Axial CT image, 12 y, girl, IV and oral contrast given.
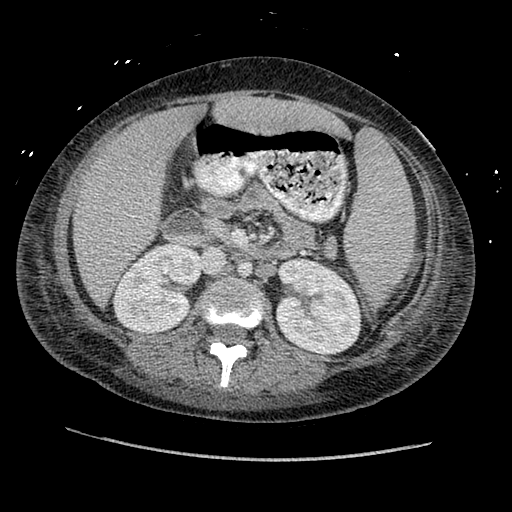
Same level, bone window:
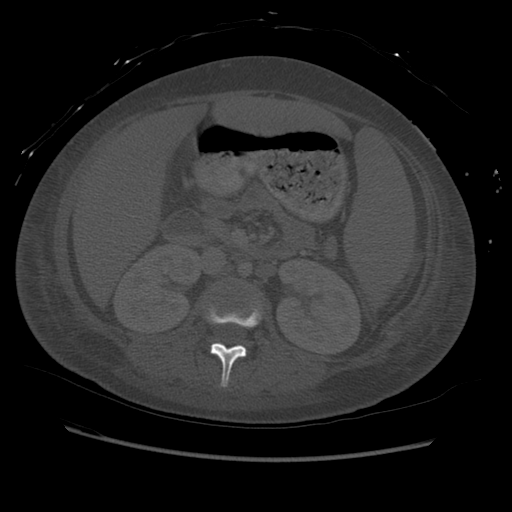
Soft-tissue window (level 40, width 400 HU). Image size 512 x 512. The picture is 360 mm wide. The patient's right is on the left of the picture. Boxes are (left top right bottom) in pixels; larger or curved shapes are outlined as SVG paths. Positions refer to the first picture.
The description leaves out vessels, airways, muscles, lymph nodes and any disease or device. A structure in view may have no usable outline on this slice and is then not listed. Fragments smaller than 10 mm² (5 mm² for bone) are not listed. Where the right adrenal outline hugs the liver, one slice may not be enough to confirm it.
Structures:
The spinal canal is at (215 324 245 342). The liver is at outline M236 97L313 104L339 117L351 130L352 138L311 128L259 135L213 119L202 120L183 138L166 167L159 234L137 255L115 284L108 306L98 305L89 296L82 280L73 237L75 199L89 164L113 135L138 118L177 106Z. The spleen is at outline M364 127L380 133L395 152L409 184L416 219L415 249L409 267L379 315L370 309L343 251V233L357 191L354 141Z. The stomach is at outline M214 123L262 137L304 130L333 136L343 149L348 171L346 196L339 215L322 225L303 221L286 210L257 178L233 197L202 191L195 177L200 156L196 135Z. Pancreas at (205 218 229 240). Duodenum: (162 209 207 246); (255 241 293 259). Small intestine at outline M255 182L261 184L275 202L291 217L314 227L320 237L334 235L338 243L336 259L332 261L309 249L299 248L284 239L279 224L269 210L246 211L229 219L206 215L198 210L200 201L205 197L237 202L248 187Z. The right kidney is at outline M164 244L187 246L198 254L200 274L189 289L187 313L176 325L163 331L131 330L116 317V289L127 270L138 259Z. Left kidney at outline M293 259L329 268L353 291L360 323L356 339L347 348L329 354L315 353L294 344L282 333L276 318V309L284 296L279 269L284 262Z. The bones are at outline M212 307L215 309L216 314L219 316L223 315L224 313L241 312V317H247L253 311L252 308H259L258 311L261 313L260 319L252 327L242 326L233 322L213 323L207 317L210 311L209 308Z; outline M215 342L222 343L227 348L239 344L246 349V354L243 357H238L232 364L229 373V378L225 386L220 384L222 380L221 360L215 354H212L210 352V346Z. Skin surface: outline M246 56H275L319 66L390 104L429 141L453 181L469 219L475 281L469 311L456 339L441 359L414 383L373 405L350 413L294 423H235L145 407L111 393L57 361L32 332L20 304L16 254L24 218L42 178L68 142L110 105L154 80L202 64Z.